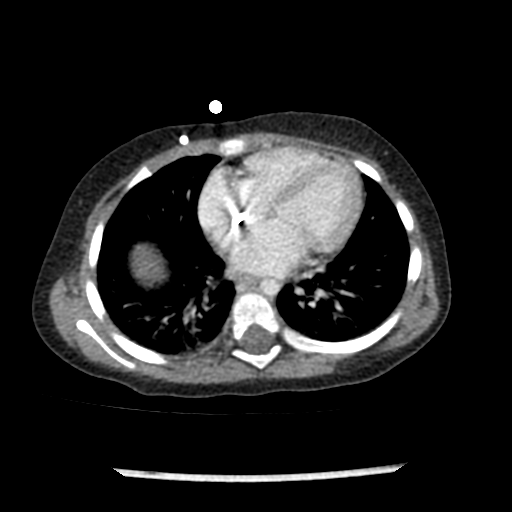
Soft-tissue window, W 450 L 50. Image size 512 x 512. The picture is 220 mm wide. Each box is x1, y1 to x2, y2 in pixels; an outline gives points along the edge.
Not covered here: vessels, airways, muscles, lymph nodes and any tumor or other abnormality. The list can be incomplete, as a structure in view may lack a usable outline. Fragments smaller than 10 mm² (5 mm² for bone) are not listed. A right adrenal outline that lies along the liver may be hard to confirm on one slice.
Axial CT, female under 2 years old, with intravenous and oral contrast.
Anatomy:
The right lung is at outline [205, 154, 217, 156, 219, 160, 201, 187, 196, 215, 205, 241, 223, 268, 218, 279, 209, 277, 205, 281, 199, 306, 204, 310, 208, 307, 208, 294, 221, 280, 232, 284, 234, 294, 227, 316, 213, 337, 201, 334, 197, 324, 201, 314, 191, 299, 182, 312, 185, 334, 174, 350, 163, 352, 125, 333, 106, 309, 97, 279, 102, 238, 112, 214, 134, 186, 180, 158] with a hole [142, 239, 156, 243, 169, 261, 172, 277, 160, 290, 143, 290, 134, 283, 127, 270, 127, 252]. Heart: outline [278, 146, 304, 147, 345, 158, 357, 171, 363, 191, 359, 215, 340, 250, 286, 277, 245, 271, 228, 263, 212, 246, 198, 218, 204, 184, 220, 161]. The spinal canal is at x1=242 y1=325 x2=271 y2=353. Esophagus: x1=244 y1=274 x2=261 y2=290. Left lung: outline [365, 178, 381, 188, 405, 231, 409, 250, 405, 284, 394, 307, 378, 323, 344, 339, 323, 339, 310, 329, 291, 326, 278, 309, 278, 295, 290, 286, 297, 305, 303, 310, 313, 310, 321, 303, 335, 317, 344, 311, 340, 296, 347, 292, 332, 283, 322, 286, 317, 278, 327, 272, 356, 228, 366, 204]. The bones are at outline [80, 319, 85, 320, 102, 341, 114, 353, 128, 362, 132, 363, 134, 366, 128, 367, 118, 361, 111, 356, 89, 334, 78, 329, 76, 323]; x1=86 y1=281 x2=104 y2=319; x1=89 y1=224 x2=102 y2=266; outline [113, 334, 120, 335, 138, 346, 157, 354, 164, 360, 164, 362, 151, 363, 138, 359, 123, 349, 116, 342]; x1=128 y1=167 x2=150 y2=187; x1=220 y1=139 x2=245 y2=155; x1=233 y1=346 x2=279 y2=368; x1=234 y1=294 x2=277 y2=339; outline [398, 313, 399, 315, 395, 323, 386, 333, 370, 345, 353, 352, 323, 353, 317, 351, 306, 351, 294, 346, 286, 339, 285, 336, 285, 332, 288, 331, 296, 336, 319, 342, 346, 342, 371, 333]; x1=356 y1=162 x2=378 y2=179; x1=398 y1=206 x2=411 y2=228; x1=408 y1=248 x2=421 y2=280. The skin surface is at outline [304, 113, 333, 116, 372, 130, 402, 156, 429, 197, 441, 229, 449, 306, 443, 322, 424, 345, 404, 359, 360, 379, 314, 387, 279, 387, 256, 393, 181, 397, 141, 393, 118, 381, 87, 373, 64, 360, 45, 343, 32, 315, 36, 281, 69, 198, 97, 162, 132, 139, 159, 128, 236, 123, 273, 114].